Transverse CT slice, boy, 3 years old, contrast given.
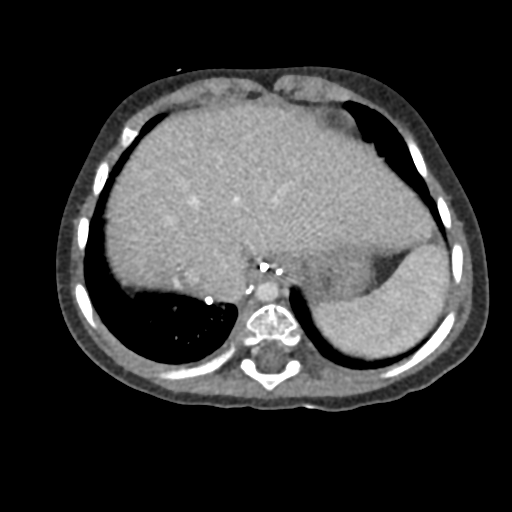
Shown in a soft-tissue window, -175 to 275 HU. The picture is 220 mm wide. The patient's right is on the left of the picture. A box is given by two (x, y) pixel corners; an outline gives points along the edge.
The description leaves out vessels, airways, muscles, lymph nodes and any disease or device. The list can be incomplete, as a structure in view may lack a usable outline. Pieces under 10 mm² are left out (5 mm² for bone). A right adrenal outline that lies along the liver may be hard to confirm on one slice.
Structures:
Right lung at outline (102, 201) (98, 215) (100, 238) (97, 254) (117, 290) (134, 302) (139, 297) (175, 296) (222, 310) (232, 305) (236, 311) (235, 319) (227, 336) (216, 348) (191, 361) (157, 361) (128, 347) (103, 321) (92, 301) (84, 269) (91, 224); (143, 118)-(159, 132). Liver: outline (242, 98) (266, 99) (290, 106) (369, 149) (423, 206) (430, 222) (425, 239) (398, 250) (355, 242) (306, 259) (281, 254) (253, 255) (245, 262) (242, 292) (233, 301) (174, 287) (129, 285) (110, 258) (107, 216) (114, 187) (134, 152) (154, 128) (171, 116) (197, 106). The spinal canal is at (254, 343)-(284, 371). Esophagus at (267, 262)-(290, 281). Left lung at outline (294, 286) (298, 286) (305, 291) (317, 325) (324, 335) (338, 348) (350, 354) (367, 358) (401, 355) (400, 357) (389, 364) (367, 369) (342, 367) (324, 358) (305, 335) (290, 309) (288, 298) (290, 290); outline (349, 100) (367, 104) (379, 110) (397, 127) (407, 144) (415, 167) (424, 179) (435, 202) (441, 230) (415, 195) (388, 170) (362, 139) (352, 118) (344, 108) (344, 103). Stomach: outline (347, 245) (361, 246) (369, 254) (366, 285) (360, 293) (352, 297) (340, 300) (322, 300) (312, 288) (307, 263) (312, 258). Spleen at outline (430, 243) (439, 244) (445, 250) (448, 282) (439, 316) (419, 341) (392, 355) (367, 358) (344, 351) (322, 333) (314, 314) (318, 303) (365, 296) (380, 286) (409, 254). Skeleton at (75, 284)-(95, 326); (78, 218)-(88, 248); (94, 163)-(108, 194); (122, 128)-(136, 145); outline (232, 348) (233, 351) (231, 354) (219, 366) (206, 373) (173, 379) (162, 375) (174, 371) (176, 372) (179, 370) (188, 370) (203, 366) (224, 355); outline (245, 359) (252, 361) (255, 366) (255, 370) (260, 374) (280, 374) (286, 369) (288, 363) (293, 360) (299, 363) (299, 368) (295, 374) (282, 380) (271, 389) (268, 389) (259, 381) (244, 371) (241, 367) (241, 364); (245, 304)-(299, 345); outline (451, 313) (453, 314) (453, 323) (449, 331) (437, 347) (424, 358) (407, 369) (395, 375) (385, 375) (394, 368) (399, 367) (409, 361) (431, 338) (443, 321); (409, 143)-(426, 176); (438, 198)-(450, 227); (452, 245)-(462, 281). The outer skin contour is at outline (294, 66) (340, 68) (371, 77) (400, 95) (428, 127) (469, 200) (483, 241) (489, 299) (485, 326) (477, 344) (461, 362) (429, 385) (390, 401) (347, 410) (183, 404) (123, 383) (97, 365) (79, 346) (64, 319) (57, 290) (56, 252) (62, 215) (98, 133) (123, 100) (156, 80) (193, 70).